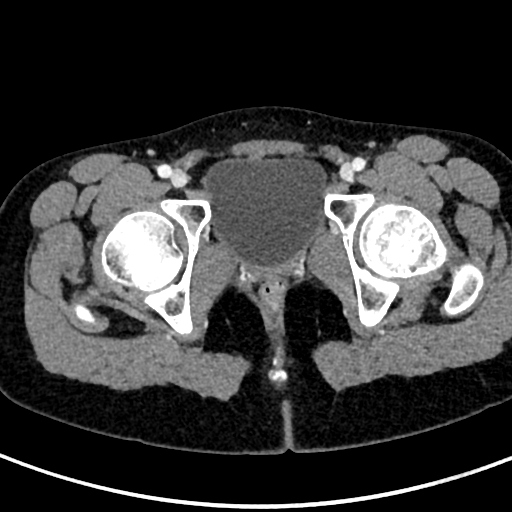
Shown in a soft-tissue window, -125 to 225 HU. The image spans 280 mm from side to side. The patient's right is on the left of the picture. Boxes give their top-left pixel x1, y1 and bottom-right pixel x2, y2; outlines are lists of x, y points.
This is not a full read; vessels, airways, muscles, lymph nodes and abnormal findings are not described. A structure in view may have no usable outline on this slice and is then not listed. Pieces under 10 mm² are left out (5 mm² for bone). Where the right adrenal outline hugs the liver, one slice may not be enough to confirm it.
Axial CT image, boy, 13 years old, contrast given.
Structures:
The head of the right femur is at x1=75 y1=303 x2=95 y2=322; outline [135, 212, 154, 212, 168, 219, 174, 227, 175, 243, 182, 252, 181, 265, 175, 276, 166, 285, 152, 291, 136, 289, 114, 280, 106, 273, 101, 261, 102, 247, 110, 231, 120, 219]; area 15.8 cm². Bladder at outline [238, 158, 305, 159, 319, 163, 324, 169, 326, 177, 320, 227, 307, 248, 293, 259, 272, 266, 247, 266, 220, 241, 204, 176, 216, 163]; area 32.6 cm². The rectum is at outline [276, 275, 281, 276, 287, 280, 279, 302, 277, 319, 273, 318, 269, 314, 258, 293, 258, 285, 260, 282, 265, 278]; area 2.5 cm². Upper left femur at outline [395, 203, 412, 206, 429, 220, 447, 252, 442, 265, 417, 275, 392, 278, 380, 275, 367, 264, 359, 245, 360, 228, 373, 210]; outline [465, 263, 473, 264, 479, 270, 482, 277, 481, 289, 473, 303, 464, 311, 453, 315, 447, 314, 443, 307, 454, 283, 452, 268, 454, 266]; area 19.3 cm². Remaining bones: outline [196, 199, 208, 203, 210, 218, 199, 232, 197, 250, 193, 257, 189, 280, 189, 309, 192, 328, 188, 333, 180, 333, 145, 299, 150, 294, 159, 292, 172, 284, 177, 285, 182, 279, 188, 261, 189, 246, 184, 227, 163, 210, 161, 203, 165, 200]; outline [328, 194, 371, 194, 373, 196, 373, 203, 359, 218, 352, 234, 353, 257, 360, 269, 368, 271, 376, 278, 396, 284, 398, 290, 384, 315, 372, 326, 367, 326, 360, 321, 356, 284, 343, 240, 345, 234, 338, 224, 326, 215, 324, 210, 325, 197]. Body surface (skin): outline [254, 106, 290, 106, 353, 120, 454, 130, 481, 138, 510, 155, 510, 405, 496, 407, 439, 431, 366, 449, 323, 455, 212, 457, 163, 451, 77, 431, 33, 415, 1, 396, 1, 198, 33, 168, 62, 154, 147, 136, 212, 114].